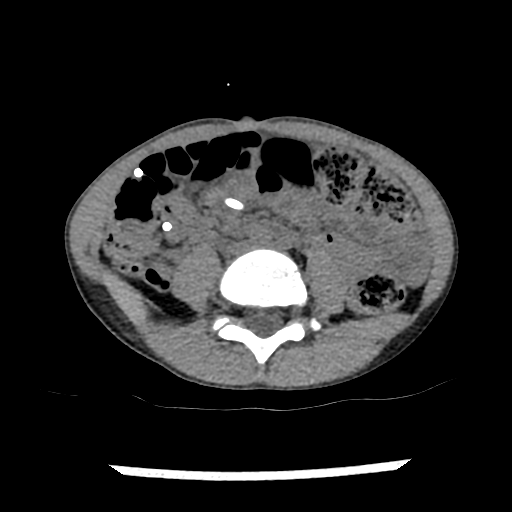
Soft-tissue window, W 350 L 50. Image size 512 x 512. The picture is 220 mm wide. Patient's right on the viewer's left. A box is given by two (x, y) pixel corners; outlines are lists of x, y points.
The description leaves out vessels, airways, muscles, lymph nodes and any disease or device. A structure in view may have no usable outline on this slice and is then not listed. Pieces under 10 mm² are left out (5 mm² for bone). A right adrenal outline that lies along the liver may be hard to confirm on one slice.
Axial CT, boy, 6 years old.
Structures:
Large bowel at outline (143, 175) (155, 183) (159, 194) (160, 253) (172, 274) (171, 287) (164, 292) (123, 274) (107, 258) (102, 246) (108, 215) (121, 182) (128, 177) (138, 179); outline (269, 136) (305, 138) (361, 152) (406, 183) (417, 202) (426, 230) (400, 232) (376, 221) (332, 211) (314, 191) (297, 187) (258, 160) (260, 145); (346, 271)-(407, 316). The small bowel is at outline (246, 130) (262, 134) (256, 150) (259, 164) (294, 188) (314, 193) (329, 212) (379, 224) (400, 235) (427, 234) (432, 243) (432, 255) (425, 280) (412, 287) (395, 273) (374, 269) (347, 282) (331, 253) (320, 249) (294, 249) (259, 238) (201, 241) (174, 267) (161, 251) (164, 245) (158, 184) (146, 173) (135, 177) (131, 172) (143, 158) (154, 152). The bone is at outline (220, 319) (225, 319) (230, 324) (248, 330) (260, 338) (267, 338) (279, 330) (293, 324) (298, 324) (301, 326) (303, 329) (303, 335) (299, 339) (289, 339) (282, 342) (264, 361) (261, 362) (241, 341) (226, 339) (220, 335) (215, 327) (216, 322); outline (255, 250) (277, 252) (295, 265) (305, 288) (305, 299) (301, 303) (254, 305) (237, 303) (224, 296) (221, 283) (226, 271) (241, 256). The body surface (skin) is at outline (270, 118) (309, 118) (333, 124) (386, 146) (420, 170) (445, 201) (453, 220) (457, 236) (455, 273) (445, 299) (429, 324) (400, 353) (359, 377) (303, 391) (242, 391) (201, 385) (179, 377) (137, 353) (98, 320) (82, 298) (72, 276) (64, 241) (66, 224) (74, 204) (88, 186) (119, 158) (157, 136) (198, 120) (248, 122).